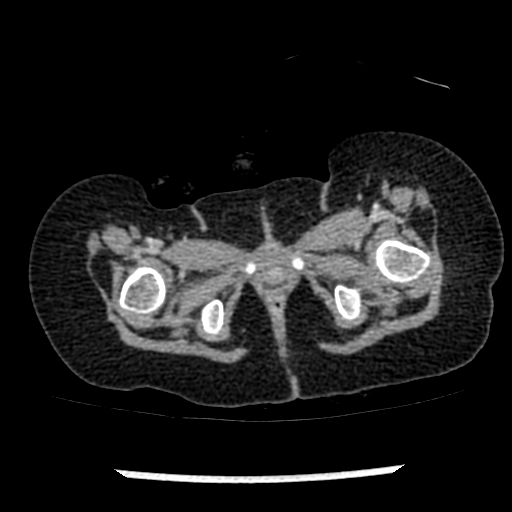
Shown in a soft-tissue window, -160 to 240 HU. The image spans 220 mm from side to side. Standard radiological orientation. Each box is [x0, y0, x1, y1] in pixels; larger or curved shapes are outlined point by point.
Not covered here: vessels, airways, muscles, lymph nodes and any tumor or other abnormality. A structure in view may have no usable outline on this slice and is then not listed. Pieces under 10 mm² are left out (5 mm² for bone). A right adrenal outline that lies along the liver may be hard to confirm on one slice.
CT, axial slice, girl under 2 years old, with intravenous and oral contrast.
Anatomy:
| Label | Position |
|---|---|
| Rectum | [263, 294, 286, 315] |
| Right proximal femur | [120, 267, 164, 314] |
| Left proximal femur | [376, 241, 429, 282] |
| Other bones | [202, 300, 223, 333]; [246, 263, 254, 273]; [292, 257, 303, 269]; [335, 286, 359, 319] |
| Outer skin contour | outline 374,132 412,134 445,148 476,178 497,223 501,254 487,290 489,312 485,334 464,361 430,375 393,383 310,394 296,399 225,404 195,401 152,385 99,385 83,377 61,355 34,303 29,267 36,233 49,209 68,189 95,176 126,176 142,187 154,207 169,210 195,206 203,198 216,193 260,188 277,180 306,178 323,188 320,196 323,199 332,184 329,168 332,151 354,136 |